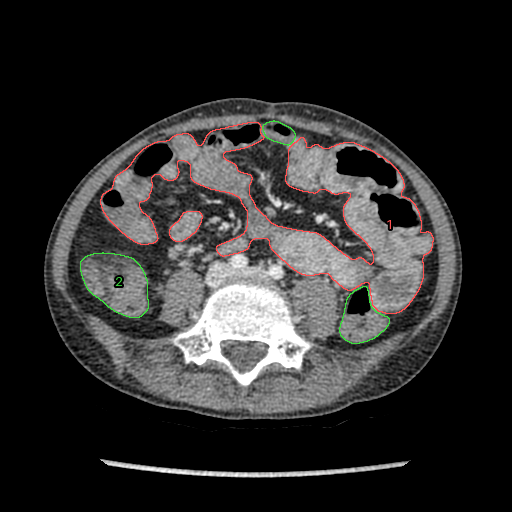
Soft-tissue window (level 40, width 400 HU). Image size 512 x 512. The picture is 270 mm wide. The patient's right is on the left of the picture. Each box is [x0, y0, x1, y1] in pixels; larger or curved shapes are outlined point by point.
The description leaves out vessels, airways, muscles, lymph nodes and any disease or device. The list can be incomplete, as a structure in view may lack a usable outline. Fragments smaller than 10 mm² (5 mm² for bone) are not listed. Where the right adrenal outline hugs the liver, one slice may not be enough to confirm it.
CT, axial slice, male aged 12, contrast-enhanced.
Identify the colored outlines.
1: small intestine
2: large intestine
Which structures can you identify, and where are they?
- Large intestine: outline 102,252 131,257 142,268 147,280 148,308 141,316 129,317 118,313 87,289 81,275 80,261 87,255; [262, 120, 295, 145]; [339, 286, 389, 343]; 16.1 cm²
- Small intestine: outline 247,122 260,124 263,139 244,148 226,151 223,156 239,171 251,175 249,194 255,206 272,223 316,232 352,259 361,257 370,264 373,255 344,220 343,206 350,194 334,194 325,189 313,193 289,186 285,181 289,147 300,137 304,138 307,147 318,144 328,148 354,142 379,154 398,170 404,183 401,195 415,204 421,220 420,231 428,231 433,237 431,250 422,259 420,287 404,309 396,313 378,311 372,305 367,282 347,290 327,273 305,275 297,272 271,249 266,238 253,239 247,249 238,253 220,255 216,246 239,236 246,229 247,211 237,196 194,182 190,177 190,165 183,160 177,162 179,172 175,179 167,180 155,174 151,178 149,197 139,203 153,223 158,238 155,242 140,244 133,241 103,212 100,204 102,194 112,187 115,176 146,146 182,133 190,134 200,145 212,130; [169, 211, 202, 241]; 72.1 cm²
- Bones: outline 235,284 267,289 283,301 293,331 309,345 301,355 299,367 271,362 244,385 222,361 209,358 201,364 186,361 175,339 198,322 208,300 217,291 with a hole 223,339 262,341 269,345 268,353 251,371 241,375 221,355 219,343
- Skin surface: outline 225,98 303,102 347,114 370,126 400,149 425,173 445,200 461,249 461,283 456,306 432,357 411,380 395,391 319,417 272,421 218,419 159,407 118,391 83,367 60,337 46,298 44,260 50,233 71,192 99,161 142,130 186,108